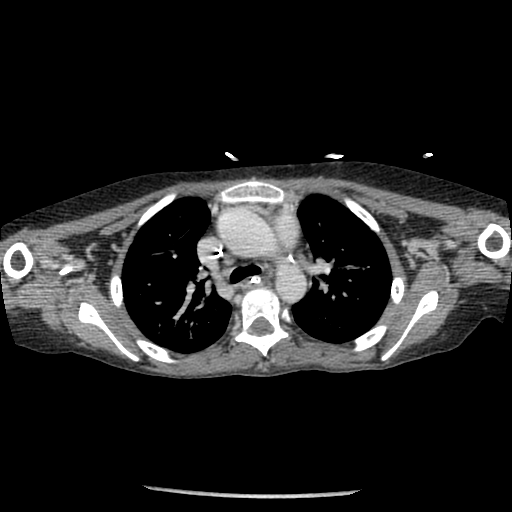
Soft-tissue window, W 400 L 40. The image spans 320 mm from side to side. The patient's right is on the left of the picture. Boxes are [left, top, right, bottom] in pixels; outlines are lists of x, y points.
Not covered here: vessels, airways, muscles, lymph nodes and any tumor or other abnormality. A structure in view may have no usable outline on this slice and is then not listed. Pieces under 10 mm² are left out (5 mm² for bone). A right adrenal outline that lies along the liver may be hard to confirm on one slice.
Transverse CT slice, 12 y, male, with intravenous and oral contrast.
On this slice:
| Label | Position |
|---|---|
| Right lung | outline 188,197 204,201 209,211 209,223 195,244 199,262 197,271 189,277 183,302 172,317 176,321 179,319 190,303 196,285 201,282 204,294 193,310 202,308 214,291 229,303 231,312 225,330 217,339 202,349 182,352 156,343 135,323 124,301 122,270 139,230 174,201 |
| Esophagus | [239, 276, 268, 288] |
| Vertebral canal | [251, 316, 270, 335] |
| Left lung | outline 314,194 330,198 346,208 378,238 391,272 389,296 376,321 356,337 339,343 325,341 306,332 294,319 292,311 292,307 308,294 314,280 318,290 324,294 328,292 329,284 323,276 328,276 336,266 334,257 326,260 313,254 302,229 299,208 with a hole 348,264 359,267 350,270 338,268 |
| Bone | [3, 242, 32, 278]; outline 82,303 87,303 96,310 98,315 114,337 125,349 137,357 137,360 134,360 126,355 99,326 92,323 83,322 79,319 78,313 80,305; [111, 276, 121, 305]; outline 138,340 143,340 163,349 172,361 166,362 153,358 139,346 137,342; outline 170,195 173,195 173,198 168,203 158,209 146,220 139,224 141,217 151,207 163,198; [222, 181, 283, 202]; outline 257,289 267,290 277,298 279,308 277,318 279,327 287,334 286,337 280,338 271,345 265,355 251,344 244,341 237,341 235,339 244,330 242,321 242,302 244,297 249,292 with a hole 260,315 270,322 274,331 271,334 264,336 250,335 246,330 252,321; [282, 311, 288, 321]; outline 347,200 354,202 367,212 377,224 378,229 373,229 363,219 352,211 346,203; outline 378,326 385,326 385,330 381,337 369,347 362,350 357,350 356,340; outline 431,291 436,292 438,295 438,300 435,308 421,315 412,325 394,351 387,358 382,359 382,357 398,342 403,335 415,313 420,300; [391, 278, 404, 302]; [478, 224, 509, 258] |
| Body surface (skin) | outline 329,157 415,170 499,199 510,214 511,229 510,297 503,312 479,324 458,345 447,351 393,367 342,373 298,371 264,377 228,375 180,379 137,373 72,353 35,351 15,338 1,298 0,282 1,227 12,220 78,194 144,174 213,170 234,164 263,167 326,163 331,161 325,159 |